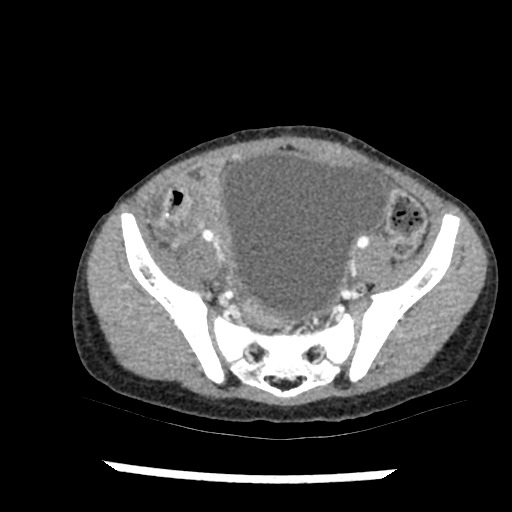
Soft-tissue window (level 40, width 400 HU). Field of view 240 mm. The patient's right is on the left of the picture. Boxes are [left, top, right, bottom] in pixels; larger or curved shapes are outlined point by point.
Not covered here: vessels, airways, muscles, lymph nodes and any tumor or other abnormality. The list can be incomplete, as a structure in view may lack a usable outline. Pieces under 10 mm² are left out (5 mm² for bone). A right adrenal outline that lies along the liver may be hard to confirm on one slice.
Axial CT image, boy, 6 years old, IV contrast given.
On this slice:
- Small bowel: outline 217,156 224,157 218,182 220,214 217,219 194,237 182,242 169,243 157,238 150,227 147,211 158,190 186,168
- Bladder: outline 278,149 331,160 364,162 387,174 395,183 383,223 358,238 351,253 342,295 333,310 320,317 295,321 276,317 242,291 234,271 220,197 224,166 229,160 245,159
- Large bowel: outline 244,297 276,319 283,322 285,324 285,327 281,330 269,330 250,323 244,318 241,311 241,303; [384, 187, 428, 260]
- Bone: outline 123,213 130,213 134,217 148,253 161,272 176,285 195,292 201,298 207,309 208,334 223,372 220,382 206,375 196,354 168,311 134,276 125,250 121,226; outline 347,314 353,320 354,340 342,362 334,363 319,343 311,345 301,354 301,358 310,364 317,365 326,360 339,370 330,381 287,397 277,396 244,382 231,369 237,360 226,359 214,331 214,320 220,317 259,335 312,335 335,326 with a hole 253,342 267,351 258,363 247,353 247,347 with a hole 271,374 290,379 297,375 307,378 298,387 283,392 263,380 265,375; outline 446,214 456,216 459,225 445,273 402,314 365,374 353,381 349,374 350,368 361,334 363,315 373,301 371,297 403,285 422,266
- Body surface (skin): outline 286,125 325,127 358,138 429,179 461,201 477,217 495,254 498,288 491,323 471,367 451,385 428,395 365,417 325,423 216,421 137,401 101,383 83,364 72,325 76,272 95,224 129,188 182,152 233,132